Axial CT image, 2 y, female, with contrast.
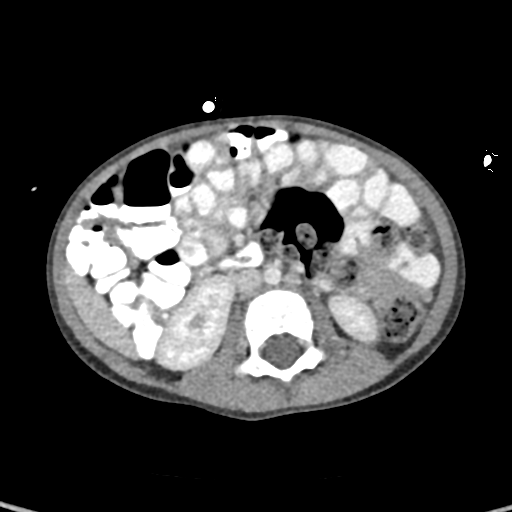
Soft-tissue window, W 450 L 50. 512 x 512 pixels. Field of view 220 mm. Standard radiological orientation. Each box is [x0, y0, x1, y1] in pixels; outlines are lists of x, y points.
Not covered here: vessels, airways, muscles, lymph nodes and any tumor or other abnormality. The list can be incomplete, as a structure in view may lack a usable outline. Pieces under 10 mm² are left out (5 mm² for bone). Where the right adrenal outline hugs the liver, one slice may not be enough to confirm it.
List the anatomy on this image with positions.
Liver: outline 67,266 105,303 129,335 135,346 135,357 128,357 108,347 87,328 78,314 65,284 64,275
Small bowel: outline 201,138 209,140 215,148 208,168 211,171 256,158 278,144 292,147 309,138 342,142 375,159 417,200 423,212 405,224 386,217 376,218 369,226 369,244 359,240 356,243 357,253 348,255 340,245 348,227 336,200 324,189 297,182 283,183 269,191 248,225 237,231 230,241 232,251 251,239 255,241 264,255 257,268 222,269 208,261 190,265 178,249 184,230 177,218 174,199 188,194 194,187 198,172 190,163 188,153; outline 400,244 406,246 419,257 431,252 440,261 442,273 431,300 427,302 409,293 383,295 371,300 359,296 357,292 363,270 384,263
Large bowel: outline 182,138 192,140 186,161 195,174 192,186 172,198 172,207 181,233 176,250 191,270 191,276 185,293 157,337 152,356 144,359 139,355 133,337 105,299 71,267 66,244 87,198 112,170 146,150; outline 244,121 299,130 304,136 298,143 277,142 254,156 211,168 218,150 211,138 226,126; outline 287,185 299,185 329,196 344,221 345,229 338,246 345,257 357,256 359,244 371,245 372,228 380,220 406,227 423,219 434,228 437,243 421,255 400,242 383,261 361,269 353,291 343,289 324,276 308,282 299,263 266,253 252,231 252,224 268,197 277,188; outline 392,296 413,297 421,302 425,307 425,316 419,327 409,338 400,343 390,340 385,335 375,309 377,300
Right kidney: outline 216,274 232,278 236,283 227,326 216,351 206,361 194,367 184,370 168,369 154,357 164,328 188,291 201,279
Left kidney: outline 335,293 355,296 369,306 375,314 379,325 379,338 377,341 360,341 343,329 331,313 328,303 329,296
Bone: outline 277,289 296,293 303,299 313,323 311,340 322,353 322,358 314,367 300,370 288,381 268,374 254,376 237,371 251,355 244,324 248,307 258,296 with a hole 284,331 297,336 306,347 306,351 291,367 279,370 263,360 258,355 257,349 270,335
Body surface (skin): outline 207,115 243,120 297,116 332,123 389,148 416,168 434,187 447,206 459,234 465,268 464,291 451,329 417,368 390,387 358,401 326,409 246,420 139,395 104,378 74,352 55,319 46,277 49,242 62,209 75,191 112,159 162,132